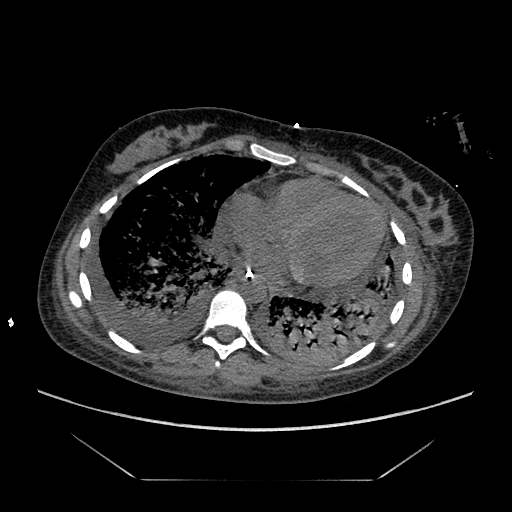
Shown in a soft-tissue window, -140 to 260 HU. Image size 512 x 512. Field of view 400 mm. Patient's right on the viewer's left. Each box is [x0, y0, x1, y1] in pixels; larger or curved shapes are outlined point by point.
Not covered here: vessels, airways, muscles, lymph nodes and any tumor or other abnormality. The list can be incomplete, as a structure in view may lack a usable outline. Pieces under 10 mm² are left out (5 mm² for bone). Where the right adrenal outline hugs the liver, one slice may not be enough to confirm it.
Pediatric CT, axial slice, girl, 15 years old.
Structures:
| Organ or tissue | Where |
|---|---|
| Spinal canal | outline 222,325 231,326 234,329 235,336 230,341 221,341 217,337 216,328 |
| Right lung | outline 215,154 252,158 264,162 267,168 237,187 219,205 208,228 203,227 202,220 198,223 197,230 189,235 190,249 187,253 190,258 184,264 173,264 161,257 148,255 137,267 136,280 113,285 106,277 100,259 100,236 124,197 165,168 198,156 |
| Heart | outline 290,171 302,172 354,192 377,204 383,213 385,233 375,256 365,269 339,285 314,288 271,282 254,262 234,256 221,240 218,216 224,202 253,180 |
| Esophagus | outline 244,264 251,264 257,270 257,276 255,280 250,283 241,282 236,277 236,270 |
| Right breast | outline 188,108 239,112 247,118 248,127 239,133 204,141 154,159 114,183 104,183 91,173 90,165 95,154 122,127 149,114 |
| Left breast | outline 350,136 381,142 449,185 470,215 470,250 453,258 437,255 402,207 342,158 340,144 |
| Skeleton | [70, 292, 81, 306]; [80, 229, 89, 247]; outline 82,273 85,275 89,283 90,295 88,298 84,295 80,285 80,275; [100, 197, 115, 212]; outline 111,332 113,332 130,343 136,351 127,351 120,347 111,338; outline 174,160 172,163 161,168 144,181 139,181 142,176 151,170; outline 224,291 235,292 242,299 245,305 244,319 249,328 249,334 262,350 261,351 246,340 242,347 231,351 222,358 213,347 203,341 204,338 212,338 219,344 228,345 237,338 243,336 242,331 237,326 227,323 221,323 213,327 206,327 206,321 210,314 212,301 219,293; outline 254,144 276,154 281,154 292,158 293,161 286,165 276,163 264,157 260,157 254,154 252,151 251,147; outline 371,343 373,344 373,347 366,355 353,363 339,367 348,357; outline 345,177 362,188 366,192 366,194 365,195 359,192 350,185 345,183 343,181; outline 400,301 403,303 403,310 399,318 395,322 392,322 390,319 390,315 395,305; [392, 223, 405, 243]; [402, 264, 411, 283] |
| Outer skin contour | outline 198,107 226,108 284,124 369,136 408,155 455,188 469,210 473,225 467,279 445,324 410,363 370,387 348,395 308,403 234,403 145,387 72,355 51,338 38,310 40,269 56,225 90,161 101,145 125,124 160,110 |